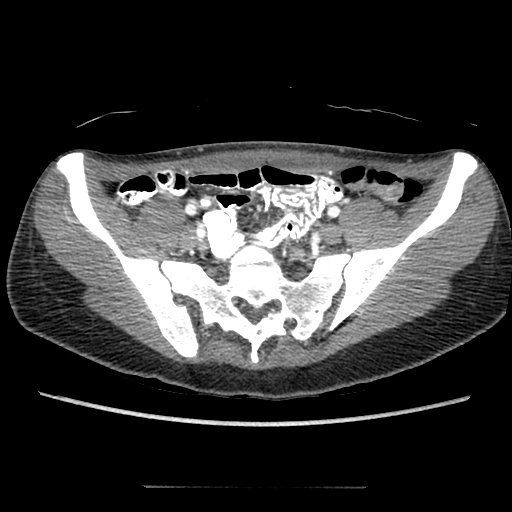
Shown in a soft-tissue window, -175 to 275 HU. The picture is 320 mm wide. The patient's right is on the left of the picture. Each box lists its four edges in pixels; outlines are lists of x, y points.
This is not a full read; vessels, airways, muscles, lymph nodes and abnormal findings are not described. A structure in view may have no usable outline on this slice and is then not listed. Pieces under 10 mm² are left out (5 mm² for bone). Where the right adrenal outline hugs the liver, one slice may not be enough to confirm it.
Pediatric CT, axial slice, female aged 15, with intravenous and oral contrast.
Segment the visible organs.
Large intestine at left=114, top=172, right=159, bottom=205; left=336, top=164, right=425, bottom=206. Small intestine at outline (264, 163) (327, 176) (343, 194) (338, 201) (324, 207) (303, 237) (286, 239) (275, 249) (247, 243) (228, 258) (215, 257) (211, 253) (206, 227) (200, 219) (199, 204) (192, 199) (169, 195) (153, 174) (161, 169) (184, 173) (229, 173). Bones: outline (459, 152) (469, 155) (476, 162) (476, 167) (465, 180) (453, 213) (442, 224) (412, 242) (365, 300) (333, 328) (331, 324) (345, 291) (343, 284) (332, 296) (321, 321) (308, 337) (296, 338) (292, 331) (297, 322) (288, 317) (283, 322) (283, 334) (273, 334) (259, 345) (256, 361) (251, 358) (252, 345) (247, 338) (236, 331) (225, 330) (217, 322) (206, 323) (196, 299) (174, 292) (173, 302) (185, 308) (197, 342) (193, 356) (179, 353) (160, 331) (112, 249) (91, 233) (74, 213) (68, 180) (58, 168) (63, 157) (82, 154) (91, 205) (125, 256) (151, 258) (160, 264) (165, 260) (196, 264) (221, 286) (229, 281) (230, 260) (245, 246) (256, 244) (262, 247) (270, 253) (288, 281) (299, 282) (309, 275) (316, 260) (323, 256) (351, 255) (361, 250) (388, 248) (401, 243) (437, 205) (454, 156) with a hole (234, 296) (256, 306) (276, 298) (282, 308) (252, 324) (232, 304). The skin surface is at outline (254, 140) (311, 142) (407, 154) (460, 149) (476, 156) (495, 180) (510, 214) (510, 297) (500, 318) (467, 343) (414, 369) (321, 395) (281, 400) (205, 395) (120, 373) (37, 336) (18, 321) (7, 294) (8, 259) (30, 193) (53, 160) (75, 149) (139, 154) (200, 144).